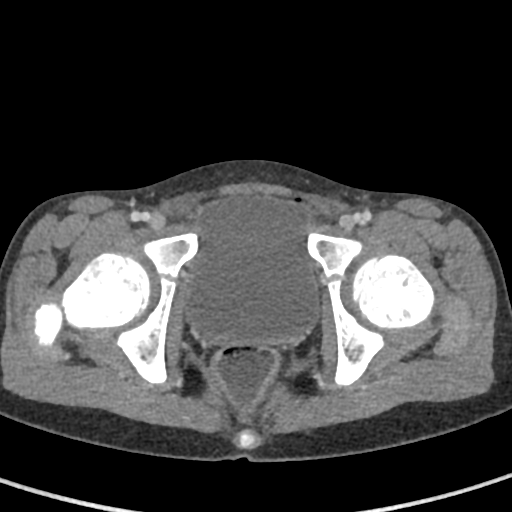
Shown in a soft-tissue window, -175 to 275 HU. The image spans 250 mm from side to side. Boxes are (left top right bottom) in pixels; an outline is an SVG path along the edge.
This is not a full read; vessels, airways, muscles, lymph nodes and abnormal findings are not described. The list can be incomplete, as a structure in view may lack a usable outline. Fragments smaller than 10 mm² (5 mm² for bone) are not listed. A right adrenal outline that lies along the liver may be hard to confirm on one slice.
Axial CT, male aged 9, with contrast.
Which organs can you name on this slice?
Upper right femur, bladder, rectum and upper left femur.
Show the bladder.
Outline M244 195L289 200L303 207L310 216L306 252L317 284L319 312L308 330L279 343L211 341L193 327L186 315L189 283L200 256L201 212L206 204L215 200Z.
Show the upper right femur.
Outline M108 252L125 254L145 270L149 293L142 313L116 327L80 328L63 324L51 346H40L34 333V313L38 306L44 302L60 301L63 291L81 271L96 256Z.
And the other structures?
Rectum: outline M242 342L272 346L280 355L279 368L269 392L252 417L245 422L237 419L210 372L211 361L217 350L229 344Z
Upper left femur: outline M383 255L407 257L431 285L434 303L422 322L405 328H383L370 322L358 309L352 294L354 275L365 261Z
Remaining bones: outline M163 277L175 284L164 340L166 378L160 383H152L138 372L117 344V341L123 332L141 325L155 309L160 300L161 279Z; outline M187 233H193L197 237V250L194 255L180 266L176 276L173 277L168 273H159L153 261L144 251V246L149 242L162 238Z; (241 434 251 445); outline M311 233L353 240L361 245V249L351 259L342 275L333 273L328 277L325 274L322 265L312 257L308 251V237Z; outline M334 280L340 281L339 297L344 309L359 325L379 334L383 342V345L373 355L361 375L348 385L338 384L335 380L338 344L328 288V284Z
Body surface (skin): outline M247 159L297 166L359 188L438 198L472 216L489 237L510 286V412L444 435L389 449L330 459L278 463L188 461L140 455L61 437L1 417V253L27 215L47 200L64 194L134 188L200 166Z